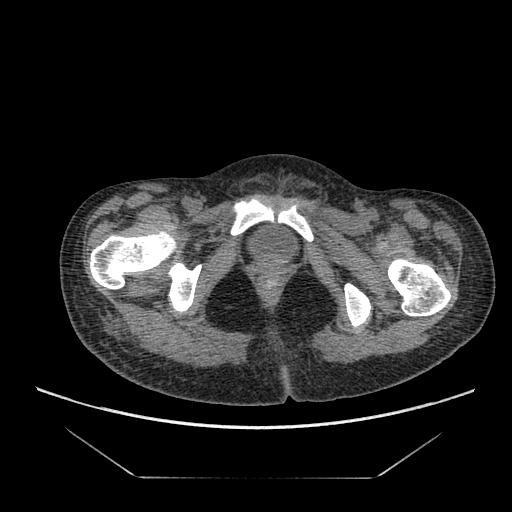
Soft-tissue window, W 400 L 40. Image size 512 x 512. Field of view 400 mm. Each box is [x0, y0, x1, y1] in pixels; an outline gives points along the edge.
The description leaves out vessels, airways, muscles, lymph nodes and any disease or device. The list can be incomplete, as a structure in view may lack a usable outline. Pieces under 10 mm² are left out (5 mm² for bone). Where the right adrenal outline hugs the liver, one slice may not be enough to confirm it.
Axial CT image, girl aged 15.
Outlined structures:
- Urinary bladder: [247, 224, 297, 263]; 9.8 cm²
- Rectum: [256, 272, 284, 306]; 4.7 cm²
- Right proximal femur: outline 160,231 166,232 174,240 176,248 158,264 140,271 122,272 120,275 124,284 118,288 105,287 94,279 90,270 90,254 110,236 144,237; 18.8 cm²
- Left proximal femur: [387, 259, 449, 315]; 14.8 cm²
- Other bones: [169, 264, 201, 311]; outline 252,200 256,200 267,208 269,208 273,213 273,219 264,219 258,221 248,226 240,233 233,235 231,233 231,230 237,216 235,206 240,202 250,202; outline 292,207 295,208 297,213 304,219 309,227 313,237 311,240 306,239 289,224 278,220 278,216 281,212 288,210; [344, 284, 370, 325]
- Skin surface: outline 266,154 288,154 312,160 368,190 425,190 448,196 464,206 481,227 493,263 493,300 480,329 446,359 413,379 374,393 333,401 290,399 276,405 255,406 200,403 151,391 111,370 76,334 62,295 60,251 75,212 90,196 116,184 151,178 196,178 239,160